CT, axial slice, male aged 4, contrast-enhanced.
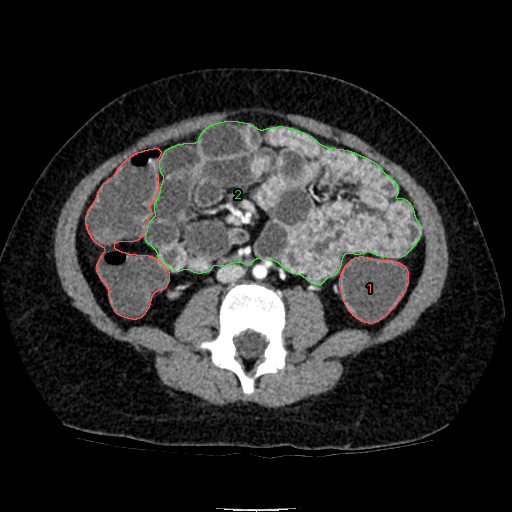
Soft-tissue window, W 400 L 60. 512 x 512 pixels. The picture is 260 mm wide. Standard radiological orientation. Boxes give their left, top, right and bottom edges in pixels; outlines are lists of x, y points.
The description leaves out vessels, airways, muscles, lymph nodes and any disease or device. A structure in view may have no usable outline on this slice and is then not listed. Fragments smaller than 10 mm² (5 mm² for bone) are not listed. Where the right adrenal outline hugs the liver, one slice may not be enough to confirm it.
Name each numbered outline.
1: large intestine
2: small intestine
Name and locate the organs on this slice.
Small intestine: outline (224, 121) (249, 123) (261, 130) (278, 126) (292, 128) (324, 146) (348, 150) (373, 161) (397, 184) (396, 197) (411, 204) (421, 226) (419, 239) (401, 257) (381, 256) (368, 251) (346, 253) (337, 272) (320, 285) (291, 273) (274, 260) (260, 258) (249, 265) (241, 262) (214, 265) (201, 273) (188, 269) (171, 270) (145, 240) (163, 180) (159, 160) (166, 149) (177, 144) (194, 143) (205, 128); 81.4 cm²
Large intestine: outline (153, 148) (161, 151) (157, 161) (158, 190) (150, 205) (152, 213) (145, 231) (139, 239) (119, 241) (114, 247) (129, 254) (156, 258) (168, 270) (169, 281) (165, 288) (152, 295) (145, 313) (132, 319) (117, 314) (110, 303) (108, 289) (96, 271) (96, 264) (105, 250) (91, 238) (85, 217) (99, 188) (117, 168) (133, 154); outline (359, 256) (396, 261) (404, 265) (408, 271) (408, 283) (400, 299) (385, 316) (372, 323) (361, 321) (352, 315) (342, 299) (339, 285) (340, 274) (344, 266) (351, 259); 30.9 cm²
Bones: outline (240, 286) (270, 290) (280, 299) (284, 314) (281, 344) (285, 356) (283, 366) (275, 372) (257, 372) (265, 360) (265, 351) (269, 343) (261, 332) (246, 328) (232, 339) (235, 347) (234, 358) (244, 374) (253, 382) (253, 389) (249, 393) (243, 389) (237, 374) (217, 365) (212, 359) (211, 351) (204, 346) (218, 337) (222, 303) (227, 295)
Skin surface: outline (211, 67) (303, 70) (359, 86) (407, 117) (434, 145) (455, 174) (475, 212) (493, 260) (503, 298) (503, 316) (489, 358) (475, 385) (452, 418) (432, 435) (410, 445) (366, 452) (161, 446) (74, 429) (55, 413) (38, 389) (22, 358) (1, 300) (1, 243) (46, 165) (96, 112) (118, 96) (152, 80)